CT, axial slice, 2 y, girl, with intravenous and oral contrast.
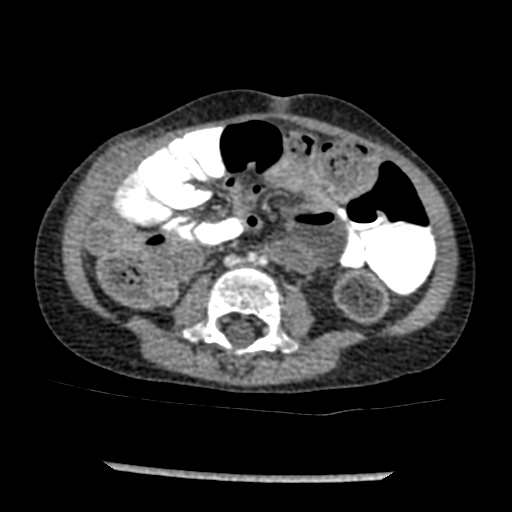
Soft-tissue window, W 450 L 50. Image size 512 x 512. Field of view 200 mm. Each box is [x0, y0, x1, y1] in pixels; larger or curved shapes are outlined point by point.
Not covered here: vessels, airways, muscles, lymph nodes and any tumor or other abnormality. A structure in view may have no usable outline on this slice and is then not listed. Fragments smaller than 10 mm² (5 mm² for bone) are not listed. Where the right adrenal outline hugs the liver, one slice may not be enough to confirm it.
Structures:
Small intestine: outline 251,117 266,118 279,125 284,134 283,157 310,171 324,194 339,204 368,192 377,181 384,159 393,160 404,168 423,198 436,243 433,265 413,292 405,296 393,291 367,261 308,273 287,267 260,252 260,244 283,230 281,213 302,199 299,194 280,187 264,187 257,194 255,207 264,220 263,225 250,233 212,245 187,281 180,279 168,260 142,244 138,230 111,206 111,197 118,185 143,160 178,136. Large intestine at outline 108,207 134,230 140,245 167,263 177,276 179,292 166,308 155,311 130,309 115,302 98,285 96,257 84,249 83,242 92,219; outline 295,129 308,130 326,137 355,135 367,139 379,152 375,180 362,191 339,201 330,194 323,177 313,165 286,154 287,137; outline 357,269 363,269 372,273 382,283 388,295 388,305 385,312 377,321 371,324 364,324 353,319 340,309 333,300 333,289 337,279 346,272. Bones: outline 240,268 252,268 273,282 278,295 279,327 287,337 296,342 295,350 284,352 279,349 262,349 239,353 238,350 246,349 270,332 269,324 253,312 243,313 234,310 215,319 214,324 229,343 229,347 203,339 190,341 183,335 184,330 209,317 208,303 217,281 226,273. The skin surface is at outline 226,90 323,94 344,100 392,132 445,183 469,229 475,258 475,287 465,326 455,344 440,360 422,371 365,387 289,395 248,395 120,375 79,357 52,332 36,295 34,250 46,209 62,183 109,138 187,102.